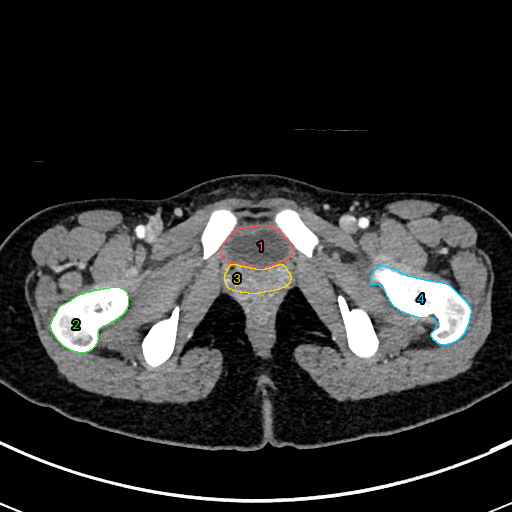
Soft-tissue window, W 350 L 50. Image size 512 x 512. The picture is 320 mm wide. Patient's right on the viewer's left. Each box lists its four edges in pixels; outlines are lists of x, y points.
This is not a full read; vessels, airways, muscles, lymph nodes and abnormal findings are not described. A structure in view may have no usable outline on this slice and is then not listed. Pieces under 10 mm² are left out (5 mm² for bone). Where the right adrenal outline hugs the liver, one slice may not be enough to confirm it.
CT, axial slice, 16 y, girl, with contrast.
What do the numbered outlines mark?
1: urinary bladder
2: right proximal femur
3: uterus and cervix
4: left proximal femur
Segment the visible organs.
| Structure | Location |
|---|---|
| Right proximal femur | outline (109, 287) (120, 287) (127, 292) (128, 306) (126, 311) (98, 330) (97, 343) (91, 350) (77, 352) (63, 346) (50, 328) (52, 317) (58, 307) (79, 294); about 13.0 cm² on this slice |
| Urinary bladder | left=220, top=225, right=292, bottom=267; about 9.3 cm² on this slice |
| Uterus and cervix | left=224, top=264, right=291, bottom=293; about 6.3 cm² on this slice |
| Left proximal femur | outline (378, 266) (390, 267) (408, 276) (450, 285) (471, 309) (464, 334) (458, 340) (445, 345) (433, 340) (430, 336) (436, 326) (433, 318) (417, 317) (400, 311) (391, 304) (382, 287) (378, 284) (370, 284) (370, 275); about 15.8 cm² on this slice |
| Other bones | outline (176, 307) (179, 309) (179, 312) (173, 350) (165, 361) (159, 365) (151, 366) (146, 361) (143, 355) (142, 343) (151, 328) (158, 322) (168, 319); left=202, top=210, right=235, bottom=258; outline (284, 210) (294, 211) (304, 225) (316, 237) (317, 243) (313, 247) (310, 257) (301, 252) (292, 243) (278, 225) (276, 217) (279, 213); outline (339, 296) (344, 299) (347, 308) (350, 311) (360, 309) (369, 318) (378, 340) (377, 348) (372, 355) (362, 357) (350, 349) (348, 345) (345, 325) (338, 303) |
| Outer skin contour | outline (236, 174) (273, 174) (344, 192) (449, 194) (470, 200) (491, 213) (511, 232) (510, 387) (458, 413) (395, 435) (317, 449) (267, 446) (250, 451) (202, 451) (158, 445) (102, 431) (30, 403) (1, 386) (2, 239) (33, 214) (57, 204) (95, 198) (156, 200) (208, 180) |